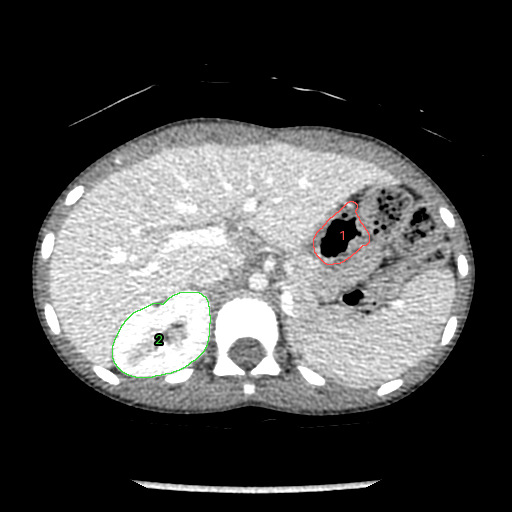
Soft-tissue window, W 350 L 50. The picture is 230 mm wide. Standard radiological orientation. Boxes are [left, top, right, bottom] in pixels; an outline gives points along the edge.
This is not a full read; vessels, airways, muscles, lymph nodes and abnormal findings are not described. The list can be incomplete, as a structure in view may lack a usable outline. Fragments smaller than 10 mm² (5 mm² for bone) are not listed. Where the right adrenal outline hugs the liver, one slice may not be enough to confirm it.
Axial CT, 6 y, female, IV and oral contrast given.
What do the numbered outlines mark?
1: stomach
2: right kidney
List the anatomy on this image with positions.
Liver: outline 264,143 357,158 393,176 395,181 373,184 352,194 300,243 260,243 215,285 181,289 133,310 115,334 111,362 106,366 86,357 64,330 51,289 56,240 77,203 112,176 168,150 194,146 249,147
Right kidney: outline 179,292 199,292 208,301 209,336 204,351 185,367 171,373 135,377 122,372 112,358 112,345 121,325 133,312 152,303 162,304
Spinal canal: outline 240,339 253,339 257,341 263,349 263,356 261,360 252,367 239,366 236,364 231,356 231,348 233,344
Spleen: outline 424,268 448,271 456,298 433,344 415,362 387,381 349,387 328,381 304,363 306,348 323,343 360,319 387,307
Stomach: outline 349,201 357,204 355,211 369,234 369,242 344,261 326,264 314,252 313,238 326,221
Large intestine: outline 377,185 399,186 420,196 440,220 450,253 445,263 414,276 379,306 352,311 340,303 340,295 377,272 389,257 385,247 368,233 352,203 355,194
Bones: [41, 233, 54, 258]; [44, 304, 59, 333]; [65, 186, 83, 204]; [94, 365, 118, 384]; [166, 368, 192, 383]; outline 235,298 257,300 264,303 275,316 277,339 269,353 257,338 251,336 238,337 229,346 225,355 243,373 218,375 214,372 220,355 215,340 216,319 222,307; [251, 356, 279, 374]; [299, 366, 324, 385]; [378, 379, 401, 395]; [440, 208, 454, 227]; [442, 317, 456, 344]; [457, 255, 468, 275]
Skin surface: outline 203,117 268,126 327,126 366,134 400,151 439,186 466,229 474,261 474,285 469,311 457,341 440,367 421,386 390,405 350,415 314,417 255,408 165,414 137,409 99,393 62,362 41,327 32,292 34,247 50,207 82,170 113,148 164,124